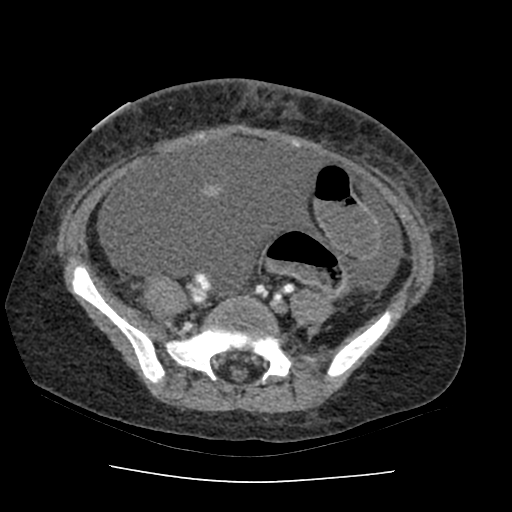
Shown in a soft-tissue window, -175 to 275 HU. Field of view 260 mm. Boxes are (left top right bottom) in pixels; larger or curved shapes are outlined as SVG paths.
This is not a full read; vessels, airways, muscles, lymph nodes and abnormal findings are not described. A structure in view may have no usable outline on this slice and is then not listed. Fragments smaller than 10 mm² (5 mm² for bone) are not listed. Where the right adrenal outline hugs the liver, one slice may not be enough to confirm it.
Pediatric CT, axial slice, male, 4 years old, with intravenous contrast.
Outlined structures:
- Small bowel: (198 182 225 198)
- Large bowel: outline M290 228L311 233L338 255L347 277V291L344 296L334 300L287 275L264 270L263 254L266 245L275 235Z; outline M329 162L340 164L348 170L356 196L379 225L380 246L378 252L371 258L353 257L338 248L327 238L314 215L312 183L318 169Z
- Bone: outline M77 267L85 269L103 300L122 319L145 334L149 339L153 346L156 359L164 372L159 379L154 382L146 377L135 349L128 337L107 315L74 291V271Z; outline M207 330H219L232 334L238 333L249 339V342L240 347L231 345L224 351L214 354L209 359L210 367L215 379H212L202 370L179 363L170 354L167 347V344L169 343L190 340Z; outline M268 337L276 340L278 348L288 359L290 362V366L288 368L287 373L284 376L270 374L263 380L262 378L264 374L270 367V361L254 351V347L251 344L252 342H255L260 339L264 340Z; outline M387 312L390 316L389 321L385 329L377 339L342 373L333 376L330 375L328 371L336 355L345 346L372 326Z
- Body surface (skin): outline M219 78L271 82L348 104L398 136L437 182L451 210L459 241L465 345L455 376L432 401L320 439L293 443L218 441L161 433L107 419L51 394L30 374L11 328L6 299L36 212L52 178L86 135L119 107L164 88Z